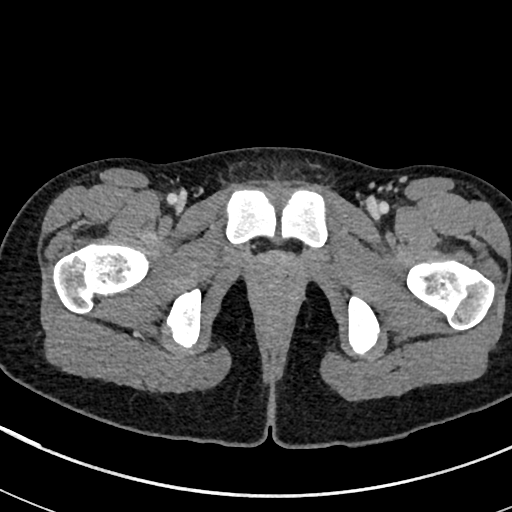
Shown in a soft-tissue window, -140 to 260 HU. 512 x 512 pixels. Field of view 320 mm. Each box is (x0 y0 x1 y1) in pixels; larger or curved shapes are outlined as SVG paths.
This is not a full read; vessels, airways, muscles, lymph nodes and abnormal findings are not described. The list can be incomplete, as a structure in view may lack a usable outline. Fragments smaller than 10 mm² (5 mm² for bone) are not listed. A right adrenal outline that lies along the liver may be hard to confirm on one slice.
Axial CT, 12-year-old female, with contrast.
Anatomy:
[{"structure": "upper right femur", "location": ["outline M92 243L121 245L142 252L149 261V267L141 280L122 291L110 294L94 293L91 310L78 314L67 309L62 303L54 286L53 270L61 258Z"]},
{"structure": "upper left femur", "location": ["outline M448 260H455L476 270L495 287L493 299L485 315L479 323L468 329L453 328L442 311L418 298L406 285L408 270L413 265Z"]},
{"structure": "remaining bones", "location": ["(93 294 97 298)", "(167 289 201 347)", "(226 190 275 244)", "(282 190 327 247)", "(348 296 379 354)"]},
{"structure": "body surface (skin)", "location": ["outline M257 146L318 150L383 168L420 164L446 166L472 174L510 197V401L374 445L290 449L269 441L254 447H224L143 437L121 431L63 409L25 390L1 373V236L40 187L62 172L96 160L135 158L173 162Z"]}]